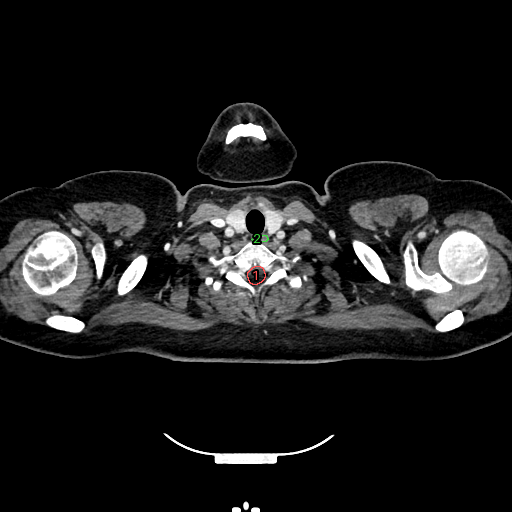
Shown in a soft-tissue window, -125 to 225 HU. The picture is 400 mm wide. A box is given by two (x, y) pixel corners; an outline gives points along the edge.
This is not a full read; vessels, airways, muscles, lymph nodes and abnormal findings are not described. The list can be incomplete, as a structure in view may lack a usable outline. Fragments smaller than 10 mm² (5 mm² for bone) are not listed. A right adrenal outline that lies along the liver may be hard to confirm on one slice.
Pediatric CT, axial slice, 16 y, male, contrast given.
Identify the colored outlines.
1: spinal canal
2: esophagus
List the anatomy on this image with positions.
[{"structure": "spinal canal", "location": ["outline (254, 266) (262, 267) (265, 273) (264, 279) (257, 284) (250, 283) (247, 277) (247, 272)"]},
{"structure": "esophagus", "location": ["(251, 235)-(268, 241)"]},
{"structure": "bones", "location": ["outline (47, 232) (58, 232) (67, 237) (73, 244) (77, 253) (75, 276) (68, 284) (59, 287) (52, 293) (39, 293) (28, 284) (20, 272) (20, 263) (29, 245) (37, 237)", "outline (53, 316) (71, 317) (81, 322) (83, 326) (78, 331) (67, 331) (64, 329) (59, 329) (52, 326) (48, 322) (48, 320)", "outline (99, 245) (103, 248) (104, 252) (103, 266) (100, 274) (98, 274) (96, 263) (93, 256) (93, 250) (95, 247)", "outline (139, 256) (142, 256) (145, 259) (145, 269) (141, 277) (130, 290) (125, 293) (120, 293) (118, 291) (118, 285) (122, 275) (130, 264)", "(206, 278)-(211, 283)", "outline (249, 243) (261, 244) (272, 254) (280, 256) (282, 258) (275, 258) (267, 268) (259, 264) (252, 264) (245, 270) (243, 270) (233, 259) (225, 259) (218, 264) (215, 264) (212, 261) (212, 259) (220, 261) (225, 258) (235, 256)", "(213, 282)-(219, 289)", "outline (238, 124) (254, 124) (260, 126) (263, 129) (265, 138) (260, 139) (251, 135) (241, 135) (227, 142) (226, 137) (228, 132)", "outline (228, 272) (238, 272) (241, 275) (241, 277) (251, 287) (251, 289) (245, 286) (238, 285) (228, 279) (226, 276)", "outline (279, 269) (283, 269) (285, 271) (285, 275) (273, 283) (267, 283) (269, 277) (276, 270)", "(290, 278)-(301, 287)", "outline (355, 242) (361, 242) (375, 252) (381, 261) (381, 264) (388, 277) (389, 280) (387, 282) (379, 280) (371, 274) (366, 268) (354, 250)", "outline (409, 243) (411, 243) (415, 250) (419, 268) (426, 275) (429, 276) (436, 273) (439, 274) (450, 284) (450, 289) (447, 291) (439, 292) (428, 288) (415, 289) (407, 284) (404, 256)", "outline (455, 310) (459, 310) (461, 312) (463, 317) (462, 322) (457, 327) (452, 329) (445, 331) (439, 330) (436, 327) (437, 325) (448, 314)", "outline (457, 232) (467, 232) (476, 236) (484, 246) (484, 254) (489, 258) (489, 264) (486, 270) (480, 279) (473, 283) (461, 283) (456, 281) (445, 274) (440, 266) (438, 259) (440, 248) (449, 236)"]},
{"structure": "skin surface", "location": ["outline (245, 102) (261, 107) (273, 117) (295, 150) (290, 175) (314, 188) (320, 188) (340, 168) (358, 162) (384, 160) (410, 164) (445, 180) (481, 182) (510, 196) (511, 336) (444, 359) (347, 358) (324, 363) (176, 361) (147, 353) (120, 352) (77, 359) (35, 351) (0, 339) (1, 198) (28, 188) (58, 186) (79, 176) (106, 170) (149, 172) (166, 178) (181, 190) (187, 190) (203, 179) (198, 155) (212, 125) (228, 107)"]}]